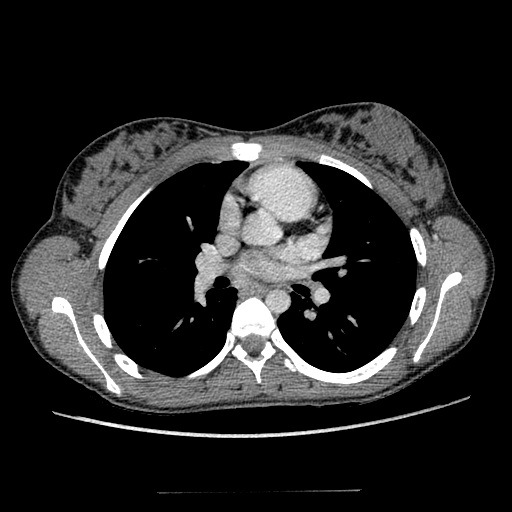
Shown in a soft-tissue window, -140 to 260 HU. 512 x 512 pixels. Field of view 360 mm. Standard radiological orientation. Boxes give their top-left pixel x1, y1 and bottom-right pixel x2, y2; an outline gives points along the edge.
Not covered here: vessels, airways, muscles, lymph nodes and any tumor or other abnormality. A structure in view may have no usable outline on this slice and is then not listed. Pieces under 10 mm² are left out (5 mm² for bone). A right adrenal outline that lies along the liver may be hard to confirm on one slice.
Axial CT image, female aged 16, IV and oral contrast given.
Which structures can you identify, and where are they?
Right breast: outline [158, 117, 212, 126, 223, 130, 226, 135, 189, 144, 161, 162, 125, 189, 93, 230, 76, 233, 60, 224, 54, 217, 54, 201, 70, 162, 111, 130]. Right lung: outline [225, 162, 238, 162, 243, 167, 221, 196, 212, 239, 202, 240, 198, 245, 193, 258, 195, 274, 191, 288, 192, 306, 217, 307, 227, 313, 223, 343, 210, 359, 182, 374, 143, 365, 119, 344, 106, 319, 104, 286, 114, 247, 136, 209, 161, 184, 193, 166] with a hole [185, 215, 189, 215, 195, 225, 192, 233, 187, 229] with a hole [146, 257, 156, 259, 141, 263, 137, 261] with a hole [186, 313, 194, 320, 190, 323, 186, 319, 172, 331, 175, 322]. Heart at outline [269, 162, 287, 162, 300, 168, 319, 187, 332, 211, 331, 233, 315, 264, 302, 277, 277, 285, 232, 275, 223, 265, 215, 246, 220, 208, 228, 188, 251, 170]. Vertebral canal at outline [250, 335, 257, 335, 264, 342, 263, 349, 255, 354, 247, 351, 244, 345, 246, 339]. The esophagus is at x1=250 y1=282 x2=263 y2=294. The left breast is at outline [362, 102, 387, 106, 403, 115, 430, 141, 441, 157, 449, 176, 449, 194, 432, 222, 426, 223, 405, 192, 389, 176, 368, 163, 316, 139, 270, 131, 321, 108]. The left lung is at outline [307, 163, 340, 170, 372, 191, 404, 227, 415, 258, 413, 295, 402, 323, 378, 353, 347, 370, 331, 370, 311, 363, 285, 339, 278, 324, 296, 298, 304, 303, 300, 311, 302, 317, 313, 322, 332, 296, 316, 274, 332, 271, 338, 278, 348, 274, 347, 254, 326, 255, 334, 230, 334, 210, 323, 189, 304, 168] with a hole [349, 313, 357, 319, 357, 326, 346, 319]. The bone is at outline [55, 297, 62, 297, 67, 300, 72, 308, 77, 329, 81, 338, 105, 372, 119, 388, 119, 393, 112, 391, 107, 387, 104, 374, 84, 351, 84, 349, 79, 343, 74, 325, 69, 317, 66, 314, 61, 312, 54, 312, 52, 310, 51, 303]; outline [96, 315, 100, 315, 105, 322, 110, 338, 111, 345, 109, 347, 104, 344, 95, 330, 93, 319]; outline [145, 192, 147, 193, 125, 221, 109, 252, 105, 264, 101, 268, 98, 265, 98, 261, 106, 240, 114, 230, 126, 210]; outline [117, 354, 124, 355, 134, 362, 140, 377, 135, 377, 124, 371, 115, 360, 115, 356]; outline [251, 297, 257, 298, 267, 307, 274, 320, 273, 329, 278, 330, 283, 340, 296, 354, 319, 370, 337, 374, 351, 372, 390, 348, 393, 348, 395, 353, 381, 369, 361, 381, 348, 384, 325, 382, 310, 377, 297, 368, 294, 370, 289, 368, 285, 361, 288, 360, 292, 365, 294, 363, 272, 340, 272, 329, 264, 336, 254, 333, 245, 336, 235, 335, 231, 348, 215, 367, 193, 376, 194, 372, 205, 366, 222, 350, 227, 335, 232, 329, 235, 310, 242, 302]; outline [240, 142, 258, 144, 261, 147, 261, 149, 258, 152, 257, 158, 254, 160, 239, 159, 234, 154, 235, 150, 232, 146, 233, 144]; outline [267, 342, 270, 343, 275, 351, 265, 360, 259, 373, 261, 380, 258, 382, 253, 371, 241, 360, 238, 359, 232, 352, 238, 345, 246, 352, 246, 355, 244, 357, 245, 359, 252, 362, 254, 360, 259, 361, 264, 357, 261, 352]; outline [322, 155, 338, 160, 354, 168, 366, 178, 370, 183, 369, 186, 343, 169, 326, 163, 321, 163, 320, 157]; outline [413, 229, 415, 229, 421, 236, 426, 249, 426, 261, 424, 264, 422, 264, 416, 256, 416, 252, 410, 236, 410, 232]; outline [420, 288, 423, 288, 425, 290, 425, 300, 418, 318, 412, 323, 410, 310, 414, 296]; outline [454, 272, 459, 272, 462, 278, 457, 284, 452, 286, 445, 292, 441, 302, 438, 319, 432, 334, 423, 348, 419, 359, 417, 361, 414, 361, 414, 354, 427, 336, 432, 326, 438, 304, 441, 286, 444, 280, 451, 273]. The body surface (skin) is at outline [353, 102, 389, 106, 423, 132, 443, 158, 458, 199, 489, 244, 493, 256, 491, 289, 473, 335, 456, 355, 406, 387, 366, 403, 148, 415, 112, 405, 52, 367, 37, 353, 12, 300, 12, 273, 23, 250, 47, 220, 66, 168, 88, 144, 122, 124, 144, 118, 183, 118, 233, 130, 261, 130, 313, 110].